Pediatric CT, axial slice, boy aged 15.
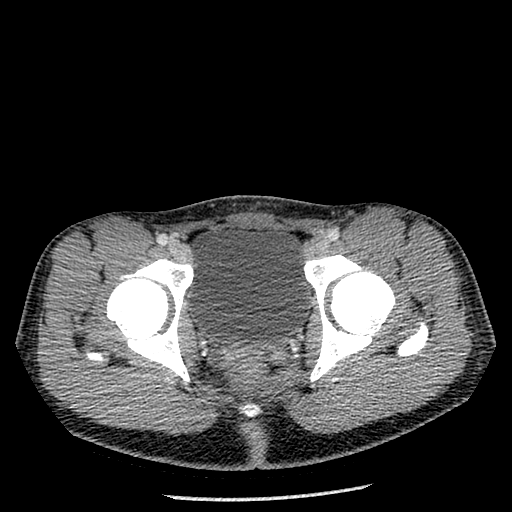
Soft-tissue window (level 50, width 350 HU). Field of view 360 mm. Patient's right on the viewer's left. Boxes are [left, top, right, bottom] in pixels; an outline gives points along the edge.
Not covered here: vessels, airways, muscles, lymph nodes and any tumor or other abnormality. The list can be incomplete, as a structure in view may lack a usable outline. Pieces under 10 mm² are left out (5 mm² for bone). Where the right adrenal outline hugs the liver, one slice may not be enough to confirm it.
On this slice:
[{"structure": "right femoral head", "location": ["[86, 353, 103, 360]", "outline 132,279 147,280 162,289 165,294 166,313 164,321 156,332 143,338 132,338 125,335 107,314 107,301 111,292 121,283"]},
{"structure": "urinary bladder", "location": ["outline 214,230 281,231 299,241 310,307 302,326 290,338 256,349 234,348 211,340 197,327 188,306 194,278 192,244 199,235"]},
{"structure": "rectum", "location": ["outline 251,355 262,358 267,363 269,371 265,380 257,390 247,396 238,396 234,394 228,387 226,383 226,373 229,366 235,360"]},
{"structure": "left femoral head", "location": ["outline 355,273 369,273 380,277 388,285 394,296 391,310 379,329 372,333 357,334 346,330 336,320 332,312 333,290 344,278", "outline 422,326 426,327 427,334 421,348 409,355 401,355 398,351 400,345 418,333"]},
{"structure": "other bones", "location": ["outline 162,259 177,264 186,264 192,271 191,282 183,295 177,326 181,359 189,378 187,380 168,367 150,360 128,346 127,340 129,338 143,339 155,333 165,333 174,318 176,308 169,288 165,284 152,279 134,278 132,276 143,267", "outline 339,254 354,262 359,269 354,273 342,275 327,285 323,295 324,313 336,330 357,335 369,334 371,340 365,347 338,360 326,372 312,380 310,376 319,357 322,343 322,320 315,289 306,278 304,267 311,260"]},
{"structure": "outer skin contour", "location": ["outline 236,195 275,196 316,204 381,202 413,210 445,227 469,261 493,330 493,349 468,397 450,411 393,441 341,459 293,469 241,473 185,469 109,451 71,432 42,396 18,349 18,326 26,295 46,246 69,226 100,214 157,212"]}]